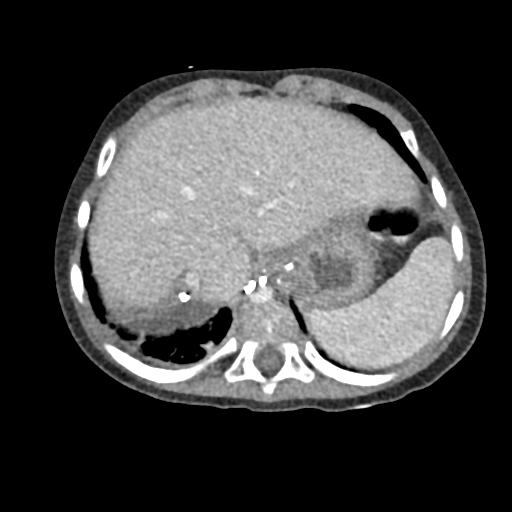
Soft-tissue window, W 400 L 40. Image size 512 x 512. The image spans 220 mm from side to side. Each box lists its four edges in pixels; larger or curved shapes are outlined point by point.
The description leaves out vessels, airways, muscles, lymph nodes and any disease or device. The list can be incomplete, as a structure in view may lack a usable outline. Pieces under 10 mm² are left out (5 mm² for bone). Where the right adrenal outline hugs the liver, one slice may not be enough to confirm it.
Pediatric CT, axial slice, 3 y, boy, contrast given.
Outlined structures:
- Liver: outline (210, 96) (299, 100) (345, 114) (373, 130) (392, 148) (417, 181) (419, 195) (412, 202) (376, 201) (340, 211) (300, 239) (277, 249) (265, 250) (247, 245) (245, 249) (252, 264) (251, 273) (247, 282) (228, 301) (208, 302) (198, 274) (189, 269) (153, 307) (135, 314) (112, 311) (102, 295) (90, 251) (90, 227) (104, 182) (122, 147) (142, 124) (173, 106)
- Right lung: left=92, top=295, right=99, bottom=307; outline (225, 309) (228, 310) (231, 319) (223, 336) (218, 341) (207, 338) (200, 342) (197, 345) (202, 350) (202, 353) (200, 354) (196, 351) (193, 354) (193, 359) (189, 361) (177, 361) (173, 359) (173, 356) (178, 350) (178, 347) (174, 342) (167, 358) (156, 355) (153, 351) (147, 352) (144, 348) (144, 345) (148, 342) (173, 338) (178, 332) (184, 332) (188, 336) (191, 330) (198, 330) (203, 327) (205, 327) (209, 332) (212, 329) (220, 311)
- Spinal canal: left=255, top=344, right=284, bottom=375
- Esophagus: left=274, top=256, right=290, bottom=275
- Stomach: outline (342, 214) (353, 217) (363, 230) (375, 267) (375, 277) (367, 293) (359, 300) (338, 308) (316, 307) (300, 296) (290, 279) (290, 248) (334, 216)
- Left lung: left=295, top=308, right=302, bottom=324; outline (351, 104) (360, 104) (377, 110) (385, 115) (394, 124) (406, 146) (417, 160) (423, 172) (424, 180) (419, 179) (378, 135) (349, 112) (348, 106)
- Spleen: outline (435, 236) (451, 245) (455, 275) (447, 311) (433, 338) (416, 353) (379, 369) (352, 367) (329, 356) (312, 333) (310, 311) (331, 311) (361, 301) (390, 280) (418, 244)
- Large intestine: left=363, top=203, right=424, bottom=243
- Bones: left=71, top=265, right=83, bottom=301; left=78, top=201, right=89, bottom=227; left=97, top=139, right=115, bottom=175; outline (231, 338) (234, 338) (236, 342) (236, 348) (234, 350) (218, 356) (204, 369) (198, 370) (190, 377) (176, 382) (156, 382) (142, 377) (118, 362) (106, 348) (107, 345) (112, 346) (150, 367) (166, 370) (179, 370) (191, 368) (206, 357) (211, 357); outline (247, 341) (257, 343) (257, 346) (252, 356) (252, 363) (265, 381) (258, 381) (254, 379) (229, 381) (226, 378) (226, 372) (231, 368) (240, 354) (243, 345); outline (285, 343) (294, 344) (297, 347) (300, 359) (304, 365) (313, 373) (313, 378) (310, 381) (305, 382) (295, 377) (285, 377) (277, 380) (271, 393) (267, 393) (264, 391) (264, 387) (272, 382) (273, 378) (285, 363) (285, 350) (283, 347) (283, 344); outline (307, 342) (309, 342) (313, 346) (317, 353) (324, 360) (342, 370) (365, 375) (393, 375) (390, 379) (375, 385) (357, 385) (337, 380) (322, 372) (308, 359) (305, 354); left=401, top=130, right=417, bottom=154; left=432, top=178, right=446, bottom=206; left=442, top=292, right=463, bottom=335; left=451, top=226, right=462, bottom=260
- Skin surface: outline (301, 67) (342, 69) (379, 80) (403, 96) (432, 130) (469, 197) (483, 239) (486, 298) (481, 325) (473, 343) (456, 364) (429, 385) (398, 399) (360, 409) (266, 412) (210, 407) (165, 401) (124, 385) (97, 366) (75, 340) (64, 317) (55, 280) (55, 241) (62, 207) (98, 128) (122, 98) (162, 76) (192, 69)